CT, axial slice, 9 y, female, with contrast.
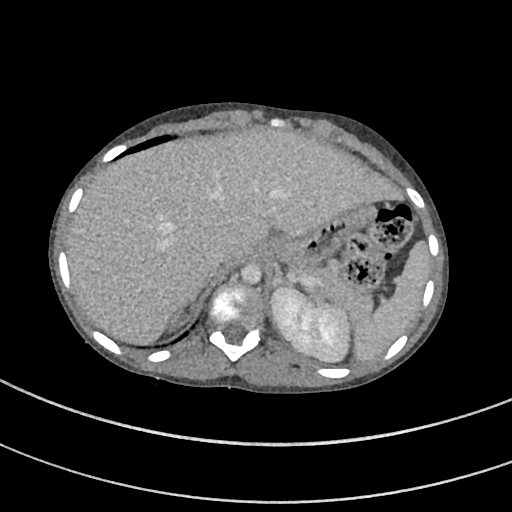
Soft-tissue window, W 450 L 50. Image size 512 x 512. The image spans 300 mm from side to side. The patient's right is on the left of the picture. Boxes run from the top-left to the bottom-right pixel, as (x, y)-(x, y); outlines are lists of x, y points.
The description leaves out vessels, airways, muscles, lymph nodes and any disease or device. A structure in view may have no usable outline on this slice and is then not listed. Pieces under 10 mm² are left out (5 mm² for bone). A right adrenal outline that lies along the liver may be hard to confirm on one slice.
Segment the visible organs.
The vertebral canal is at (223, 323)-(245, 342). The right lung is at (134, 137)-(167, 150). Liver: outline (254, 128) (290, 130) (321, 140) (388, 179) (403, 196) (359, 203) (301, 235) (272, 231) (250, 255) (230, 261) (201, 281) (168, 316) (151, 341) (135, 344) (112, 335) (83, 308) (69, 270) (68, 243) (72, 219) (93, 180) (110, 164) (161, 144). Spleen at outline (418, 241) (423, 241) (427, 246) (431, 268) (414, 322) (377, 356) (365, 361) (355, 361) (352, 357) (354, 322) (373, 315) (384, 303) (394, 297) (408, 255). The stomach is at outline (363, 205) (371, 207) (372, 221) (349, 234) (337, 252) (314, 267) (301, 267) (292, 263) (272, 244) (274, 239) (281, 235) (293, 238) (306, 236) (340, 215). Pancreas at outline (331, 260) (336, 262) (336, 272) (340, 282) (350, 290) (363, 294) (371, 302) (372, 308) (366, 314) (355, 316) (351, 314) (342, 304) (324, 297) (320, 293) (319, 284) (306, 273) (308, 271) (322, 268). Large bowel: outline (399, 202) (409, 204) (413, 210) (414, 229) (411, 236) (392, 258) (383, 280) (376, 288) (365, 291) (355, 289) (342, 279) (339, 272) (339, 261) (347, 239) (371, 225) (378, 208) (392, 208). Right adrenal at outline (210, 277) (210, 280) (197, 301) (195, 312) (192, 318) (177, 330) (171, 332) (176, 328) (169, 326) (169, 322) (174, 313) (196, 292) (201, 284). Left adrenal: (272, 272)-(292, 287). The left kidney is at outline (279, 287) (292, 288) (314, 304) (334, 305) (342, 309) (350, 328) (349, 345) (343, 359) (334, 363) (314, 359) (296, 349) (285, 338) (270, 311) (270, 298) (273, 291). Bone: (59, 253)-(69, 286); (69, 189)-(82, 211); (94, 332)-(119, 353); (104, 146)-(125, 161); (149, 350)-(169, 361); outline (252, 330) (257, 330) (258, 332) (259, 339) (257, 343) (251, 349) (243, 353) (235, 360) (230, 359) (221, 348) (210, 340) (210, 337) (214, 332) (220, 332) (224, 340) (228, 344) (240, 346) (244, 338); (213, 290)-(241, 319); (272, 120)-(281, 125); (319, 368)-(348, 377); (386, 336)-(406, 358); (407, 188)-(423, 207); (423, 281)-(433, 305); (428, 235)-(438, 255). Body surface (skin): outline (213, 102) (246, 102) (351, 118) (384, 138) (417, 174) (443, 227) (449, 273) (445, 302) (437, 323) (419, 348) (398, 366) (363, 385) (323, 393) (255, 393) (239, 389) (190, 387) (153, 379) (116, 365) (92, 348) (73, 326) (56, 293) (48, 260) (52, 221) (67, 187) (91, 158) (136, 124) (175, 108).